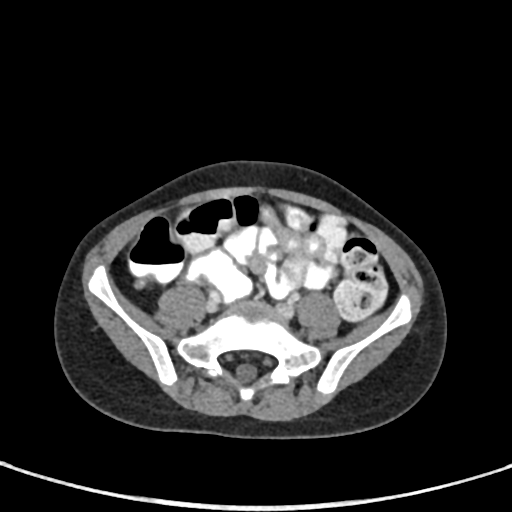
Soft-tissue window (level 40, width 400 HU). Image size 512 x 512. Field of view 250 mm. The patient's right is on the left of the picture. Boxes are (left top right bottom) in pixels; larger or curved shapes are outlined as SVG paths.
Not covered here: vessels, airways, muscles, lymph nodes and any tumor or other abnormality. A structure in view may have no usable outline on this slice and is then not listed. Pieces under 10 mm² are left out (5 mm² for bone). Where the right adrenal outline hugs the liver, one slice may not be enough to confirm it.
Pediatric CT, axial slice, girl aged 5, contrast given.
Anatomy:
| Label | Position |
|---|---|
| Large bowel | outline M242 194H252L259 200V219L255 225L237 227L211 247L197 254L188 253L182 269L169 283L158 282L146 289L134 288L127 253L147 221L159 215L173 221L197 203Z; (307 219 317 232); outline M351 234H361L376 244L378 260L387 284V297L384 304L361 321L344 319L339 314L333 299V293L343 278V247Z |
| Small bowel | outline M264 201L292 204L304 209L311 216L305 230L310 234L318 231L322 213L343 217L348 222L340 251L339 275L328 280L320 290L301 286L279 300L269 294L265 283L249 269L246 274L252 281V292L227 305H224L222 294L211 284H185L180 281L192 258L220 246L226 237L241 228L256 227L261 220Z |
| Bone | outline M99 267H102L105 271L109 287L121 309L136 324L158 337L165 345L175 373V379L172 383L166 384L160 379L152 356L139 335L118 313L90 290V280L95 270Z; outline M227 317L248 324H278L298 341L316 349L319 359L313 366L291 376L286 382L277 383L272 380V373L278 365V360L265 351H224L217 357L221 370L216 374L191 363L179 351L178 347L183 340L204 332Z; (241 389 252 399); outline M402 297L407 298L409 302L410 318L405 323L390 329L364 346L347 364L339 377L335 388L328 393L321 391L318 388V383L334 354L342 348L360 342L377 330L390 316Z |
| Body surface (skin) | outline M234 160L293 164L331 178L398 227L431 264L445 305V350L430 387L401 416L363 433L322 439H244L158 432L108 417L82 399L70 385L55 348L54 310L62 278L81 240L99 222L163 184L197 168Z |